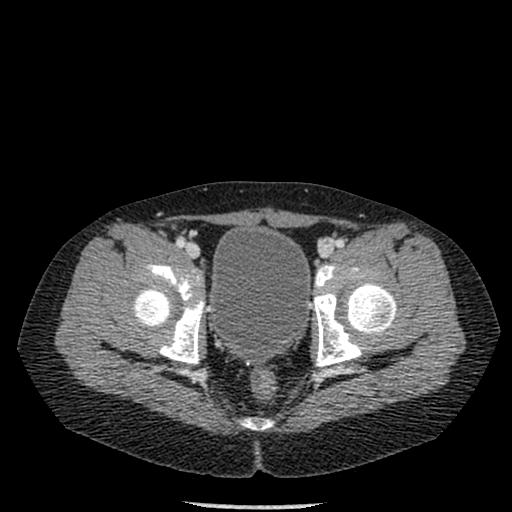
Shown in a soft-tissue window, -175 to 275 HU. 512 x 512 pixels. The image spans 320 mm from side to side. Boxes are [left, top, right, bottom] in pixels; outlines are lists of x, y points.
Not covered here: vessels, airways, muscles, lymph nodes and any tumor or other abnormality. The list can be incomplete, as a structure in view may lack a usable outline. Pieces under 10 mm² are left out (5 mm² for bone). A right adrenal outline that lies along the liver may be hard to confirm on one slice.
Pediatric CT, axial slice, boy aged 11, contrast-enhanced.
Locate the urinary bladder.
Outline 240,227 266,228 292,239 302,249 310,274 310,304 301,334 283,351 258,361 233,353 216,333 210,315 216,247 226,233.
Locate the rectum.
Outline 258,367 266,367 270,369 276,379 276,390 274,395 270,399 264,401 255,399 249,387 250,374 254,369.
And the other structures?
Right proximal femur: outline 147,291 158,292 162,294 167,301 167,315 159,323 146,323 140,319 136,312 135,305 137,299 140,295
Left proximal femur: outline 366,285 374,285 382,288 390,295 394,303 395,312 391,322 378,331 366,332 357,329 350,321 348,315 349,299 351,295 356,289
Other bones: [132, 311, 136, 315]; [152, 265, 175, 283]; outline 200,302 203,303 203,306 201,309 197,332 197,353 199,355 197,362 192,363 181,361 161,353 160,349 163,346 169,348 174,342 173,338 176,323 182,317 185,309 187,308 193,310; [179, 281, 190, 299]; [240, 420, 256, 429]; [262, 421, 272, 429]; outline 326,294 332,294 335,297 336,301 333,318 343,327 343,330 348,336 348,341 359,348 360,354 350,359 321,366 317,364 319,332 318,320 314,309 314,299 317,296; [316, 266, 332, 286]
Outer skin contour: outline 236,180 307,182 344,190 419,218 448,236 465,253 493,305 497,317 497,338 474,388 433,438 389,457 326,475 275,477 260,473 239,478 212,477 155,465 102,445 71,430 52,410 22,359 19,336 34,291 58,250 91,222 125,204 199,184